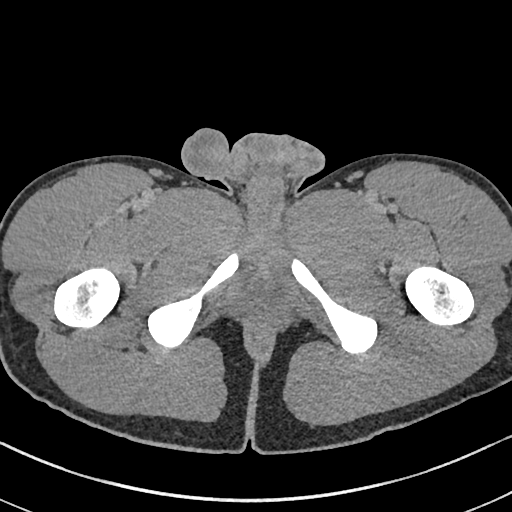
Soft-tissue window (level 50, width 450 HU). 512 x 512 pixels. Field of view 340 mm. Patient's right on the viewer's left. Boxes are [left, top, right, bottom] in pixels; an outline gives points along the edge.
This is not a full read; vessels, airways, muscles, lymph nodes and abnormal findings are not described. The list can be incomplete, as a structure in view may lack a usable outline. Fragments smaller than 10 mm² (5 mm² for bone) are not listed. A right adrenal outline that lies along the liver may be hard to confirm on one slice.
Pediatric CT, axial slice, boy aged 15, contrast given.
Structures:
| Organ or tissue | Where |
|---|---|
| Right proximal femur | outline 92,269 106,270 115,277 119,286 119,295 114,306 98,323 92,326 76,326 63,322 57,317 54,310 58,288 81,272 |
| Gonad (testis) | outline 260,135 265,135 273,139 277,143 279,147 279,154 277,157 273,159 264,159 253,152 250,146 251,143 254,138 |
| Other bones | outline 233,253 238,258 237,268 228,278 203,294 201,306 192,328 182,342 167,348 158,343 152,337 148,328 150,314 164,305 187,299 196,294 219,265; outline 295,259 299,260 308,269 334,302 352,312 375,321 377,327 376,337 374,342 364,352 351,353 342,347 341,341 321,302 293,274 291,266; outline 423,266 435,267 461,280 468,287 474,302 468,317 458,323 440,325 431,322 420,313 410,301 406,293 405,283 407,277 416,268 |
| Skin surface | outline 203,129 215,130 231,140 256,133 292,136 315,147 325,165 332,170 380,154 423,154 458,162 484,176 511,204 511,382 422,421 361,443 284,455 263,455 254,451 192,453 142,445 68,417 17,385 0,362 1,214 33,180 58,166 114,155 141,156 174,164 179,160 188,138 |